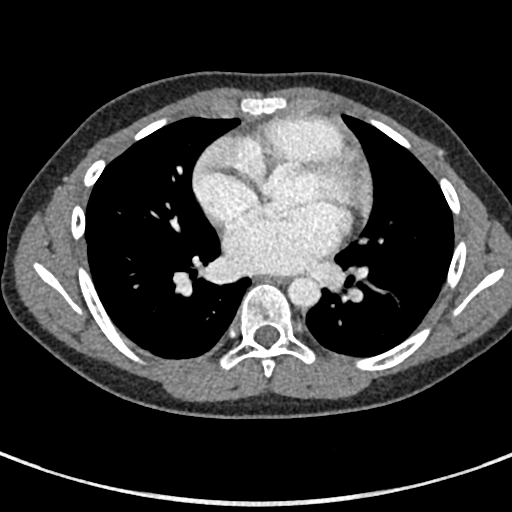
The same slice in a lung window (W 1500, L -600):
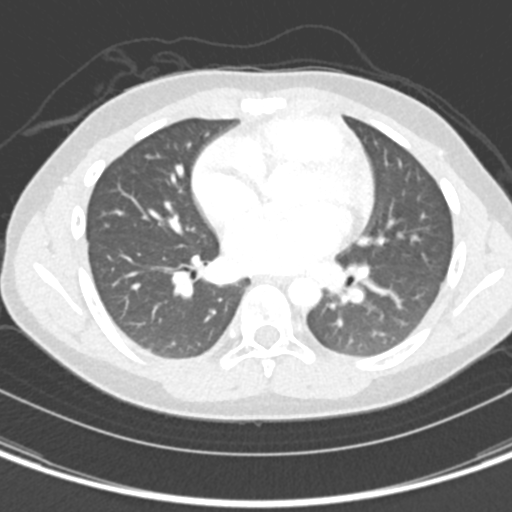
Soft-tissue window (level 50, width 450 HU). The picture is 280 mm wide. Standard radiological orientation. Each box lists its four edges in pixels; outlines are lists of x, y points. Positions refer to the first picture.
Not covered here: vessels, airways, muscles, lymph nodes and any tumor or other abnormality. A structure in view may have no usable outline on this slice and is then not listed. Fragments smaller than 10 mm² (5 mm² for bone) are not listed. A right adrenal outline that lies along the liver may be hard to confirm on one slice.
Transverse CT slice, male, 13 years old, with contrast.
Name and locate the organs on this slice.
Spinal canal: left=255, top=325, right=277, bottom=346
Right lung: outline (187, 118) (235, 119) (237, 124) (205, 145) (191, 168) (193, 201) (215, 233) (219, 252) (207, 262) (195, 254) (186, 267) (183, 267) (184, 263) (175, 270) (165, 267) (171, 273) (173, 294) (190, 298) (194, 293) (193, 284) (198, 280) (216, 286) (237, 285) (245, 278) (249, 282) (229, 324) (207, 350) (190, 357) (164, 357) (130, 338) (106, 310) (88, 260) (86, 211) (94, 185) (111, 162) (143, 138) with a hole (178, 163) (184, 168) (181, 176) (175, 171) with a hole (174, 213) (182, 227) (180, 234) (167, 223) (167, 218)
Left lung: outline (346, 116) (376, 128) (421, 164) (437, 183) (451, 213) (453, 227) (453, 248) (447, 273) (432, 304) (403, 340) (374, 355) (350, 355) (325, 347) (306, 323) (308, 312) (320, 301) (324, 290) (337, 295) (342, 304) (363, 301) (364, 292) (360, 284) (383, 295) (391, 292) (369, 280) (370, 268) (367, 265) (353, 264) (344, 268) (336, 260) (336, 256) (351, 244) (363, 246) (370, 240) (363, 232) (374, 205) (370, 163) (359, 139) (346, 124)
Heart: outline (298, 112) (339, 116) (356, 139) (371, 179) (369, 214) (359, 233) (313, 271) (299, 274) (244, 273) (233, 267) (224, 255) (219, 234) (196, 196) (193, 188) (196, 163) (212, 143) (241, 124) (265, 116)
Esophagus: left=255, top=275, right=290, bottom=286
Bones: outline (35, 263) (40, 264) (57, 280) (70, 299) (81, 310) (81, 313) (78, 313) (54, 287) (43, 280) (34, 267); left=71, top=206, right=84, bottom=238; outline (80, 269) (82, 269) (89, 277) (97, 297) (115, 331) (127, 348) (140, 360) (134, 360) (120, 351) (108, 339) (98, 325) (82, 293) (79, 282); left=84, top=160, right=104, bottom=186; left=135, top=119, right=165, bottom=139; outline (263, 285) (272, 286) (282, 294) (288, 305) (292, 334) (312, 352) (314, 359) (312, 362) (306, 363) (290, 353) (267, 357) (252, 356) (244, 358) (226, 369) (222, 367) (221, 360) (240, 345) (243, 339) (241, 330) (243, 303) (254, 288) with a hole (265, 323) (273, 325) (280, 332) (279, 339) (268, 350) (253, 340) (254, 331); left=242, top=98, right=285, bottom=114; left=262, top=360, right=274, bottom=376; outline (426, 329) (429, 331) (423, 342) (407, 357) (394, 366) (380, 370) (368, 370) (358, 367) (357, 363) (359, 361) (382, 354); outline (372, 120) (381, 122) (397, 132) (407, 141) (409, 146) (406, 147) (393, 139) (374, 125) (371, 121); outline (443, 179) (447, 180) (455, 190) (459, 202) (459, 210) (457, 213) (452, 210) (444, 195) (440, 184) (441, 180); outline (461, 242) (463, 242) (466, 249) (465, 261) (461, 275) (456, 284) (452, 287) (448, 282) (448, 272) (454, 253); outline (500, 269) (503, 269) (502, 275) (495, 282) (480, 290) (470, 299) (461, 311) (455, 315) (455, 309) (483, 279) (489, 274)
Skin surface: outline (204, 70) (344, 74) (390, 88) (434, 112) (510, 196) (510, 335) (442, 381) (400, 401) (363, 411) (294, 419) (212, 419) (145, 407) (97, 387) (35, 341) (1, 303) (1, 253) (20, 197) (64, 141) (101, 106) (148, 82)